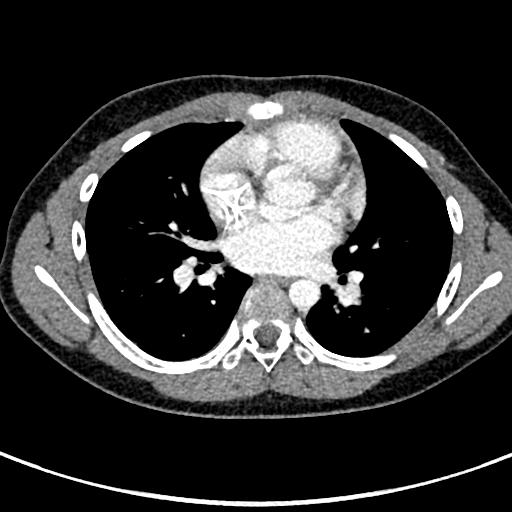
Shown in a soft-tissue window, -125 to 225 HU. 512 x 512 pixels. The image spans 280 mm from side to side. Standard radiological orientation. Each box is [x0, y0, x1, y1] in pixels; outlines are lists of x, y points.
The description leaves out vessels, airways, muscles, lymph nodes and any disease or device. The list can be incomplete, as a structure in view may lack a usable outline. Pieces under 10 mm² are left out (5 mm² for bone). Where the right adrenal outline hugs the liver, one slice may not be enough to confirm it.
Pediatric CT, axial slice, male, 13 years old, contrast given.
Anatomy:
Vertebral canal: [255, 325, 278, 346]. Right lung at outline 223,122 236,122 240,126 203,158 197,172 197,195 215,234 206,239 195,237 188,227 182,229 174,217 166,224 168,231 157,229 145,233 167,236 192,250 219,256 214,261 203,261 193,253 181,257 179,264 171,270 171,281 178,296 194,283 213,292 219,278 228,279 230,269 247,276 250,283 229,324 208,349 184,359 164,359 143,349 108,312 92,272 86,245 88,207 104,175 149,138 183,124 with a hole 181,179 190,188 189,198 179,189. Left lung: outline 345,120 372,130 408,156 439,192 451,226 447,272 429,308 397,340 371,355 344,355 327,349 312,334 306,322 309,313 322,300 324,288 334,299 331,308 336,314 342,309 360,306 365,295 361,285 364,272 361,269 340,271 333,260 339,248 345,246 350,254 359,248 356,243 348,241 368,205 364,165 356,144 342,126 with a hole 375,236 380,238 380,247 372,250 369,246. Heart: outline 290,117 315,118 337,124 351,140 363,171 365,207 345,241 332,250 332,273 325,279 246,273 234,267 220,250 216,225 199,186 204,162 229,138 252,124. Esophagus at [258, 275, 291, 288]. The bone is at outline 36,266 43,268 49,274 63,294 79,311 86,316 88,319 87,322 81,319 73,311 57,291 40,280 34,269; [71, 221, 85, 259]; [80, 174, 97, 201]; outline 89,294 95,297 113,324 127,339 148,355 162,361 190,361 208,354 224,339 234,320 238,328 238,338 226,352 227,354 239,346 244,338 242,328 251,319 259,324 252,331 258,344 256,348 258,353 272,353 278,349 276,342 282,329 272,320 278,319 288,326 291,341 269,371 250,350 244,347 239,353 237,363 229,369 223,366 226,356 224,354 210,367 185,373 157,372 131,361 106,337 93,316 88,300; [122, 131, 149, 151]; [249, 102, 281, 119]; outline 298,319 301,321 304,329 320,346 334,354 350,358 370,358 393,355 394,358 385,365 375,369 363,371 344,369 332,363 321,361 315,355 309,363 304,363 298,356 295,349 296,346 301,346 304,348 307,346 300,340 294,331; outline 391,134 400,137 416,149 424,159 426,166 420,165 397,145 391,139; outline 458,263 461,266 461,273 457,287 447,307 443,312 438,314 437,301 440,292 448,275; [446, 197, 462, 232]; outline 498,271 501,273 501,279 495,285 487,287 475,295 458,316 450,323 447,323 446,320 483,283 484,280 488,276. Body surface (skin) at outline 198,74 342,76 406,96 438,116 497,185 510,195 510,339 442,383 398,403 364,411 293,419 210,419 149,409 97,389 45,353 1,310 1,241 20,195 46,161 101,106 149,84.